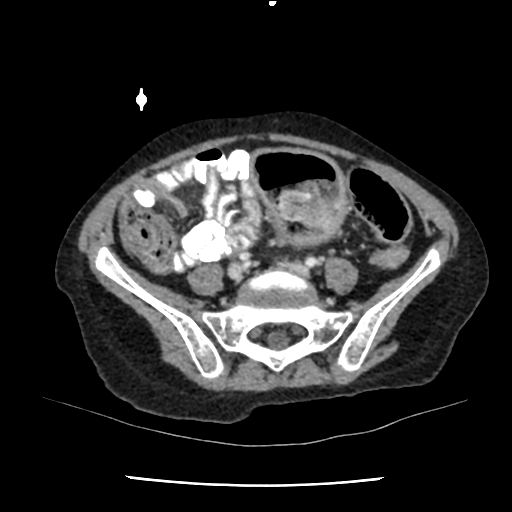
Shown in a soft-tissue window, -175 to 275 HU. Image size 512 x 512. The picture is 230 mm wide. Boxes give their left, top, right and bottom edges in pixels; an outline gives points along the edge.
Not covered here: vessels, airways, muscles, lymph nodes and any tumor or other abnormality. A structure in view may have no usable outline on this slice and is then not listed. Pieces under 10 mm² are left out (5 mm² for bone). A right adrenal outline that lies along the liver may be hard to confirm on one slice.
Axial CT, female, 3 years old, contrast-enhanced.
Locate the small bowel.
Outline (211, 147) (225, 153) (234, 148) (248, 151) (249, 183) (259, 200) (263, 216) (261, 236) (253, 247) (245, 251) (220, 261) (200, 263) (178, 274) (175, 272) (174, 251) (178, 241) (204, 217) (200, 203) (204, 186) (196, 181) (187, 181) (172, 191) (189, 212) (184, 218) (178, 218) (175, 205) (163, 198) (157, 199) (152, 207) (145, 207) (135, 197) (132, 187) (138, 180); left=157, top=213, right=172, bottom=229.
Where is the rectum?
Outline (287, 190) (304, 191) (338, 205) (342, 212) (342, 222) (337, 234) (328, 242) (316, 246) (298, 246) (280, 237) (272, 222) (271, 202) (277, 195).
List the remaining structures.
Large bowel: outline (128, 192) (143, 208) (152, 212) (172, 232) (175, 245) (172, 252) (173, 270) (171, 273) (167, 275) (153, 273) (135, 261) (124, 249) (120, 240) (117, 214) (120, 202); outline (265, 145) (292, 146) (323, 154) (339, 166) (345, 185) (349, 169) (358, 164) (386, 177) (401, 193) (411, 211) (412, 221) (407, 234) (411, 252) (405, 262) (390, 270) (377, 270) (369, 264) (370, 256) (386, 245) (376, 239) (369, 225) (357, 214) (346, 189) (345, 207) (299, 188) (282, 190) (271, 199) (268, 208) (264, 207) (252, 184) (249, 161) (254, 149)
Bone: outline (102, 247) (107, 248) (121, 268) (140, 287) (195, 322) (212, 343) (221, 360) (223, 368) (219, 374) (211, 378) (203, 376) (173, 323) (151, 304) (96, 267) (96, 257); outline (238, 305) (264, 309) (315, 306) (327, 313) (349, 312) (352, 319) (337, 339) (325, 348) (312, 351) (277, 371) (244, 353) (227, 350) (202, 319) (205, 312) (220, 313) with a hole (272, 319) (290, 319) (303, 324) (308, 331) (307, 338) (282, 351) (268, 351) (260, 344) (252, 344) (245, 338) (245, 333) (255, 324); left=250, top=271, right=306, bottom=290; outline (431, 249) (437, 251) (440, 260) (439, 265) (409, 289) (384, 316) (359, 367) (350, 371) (345, 369) (338, 363) (338, 359) (346, 340) (362, 316) (410, 278)
Body surface (skin): outline (281, 111) (316, 114) (345, 126) (455, 200) (473, 223) (485, 250) (488, 277) (483, 296) (443, 367) (424, 383) (266, 407) (230, 423) (169, 419) (140, 411) (106, 387) (86, 351) (72, 307) (56, 278) (56, 259) (64, 235) (76, 214) (104, 181) (132, 154) (163, 132) (197, 120)